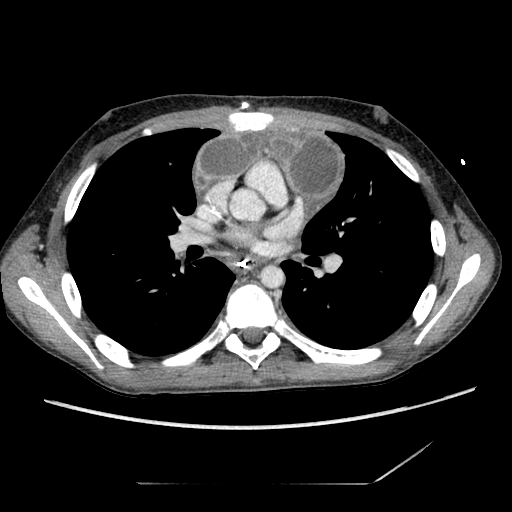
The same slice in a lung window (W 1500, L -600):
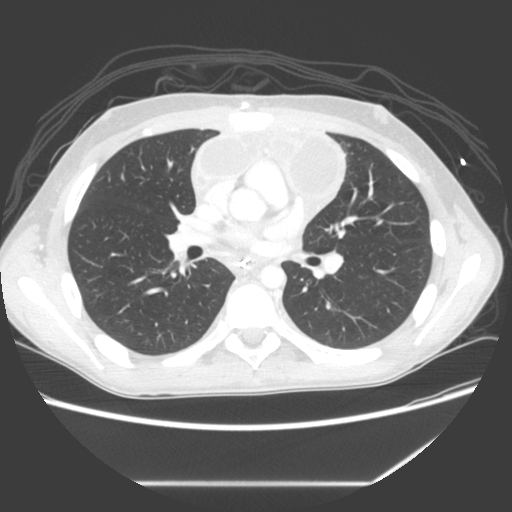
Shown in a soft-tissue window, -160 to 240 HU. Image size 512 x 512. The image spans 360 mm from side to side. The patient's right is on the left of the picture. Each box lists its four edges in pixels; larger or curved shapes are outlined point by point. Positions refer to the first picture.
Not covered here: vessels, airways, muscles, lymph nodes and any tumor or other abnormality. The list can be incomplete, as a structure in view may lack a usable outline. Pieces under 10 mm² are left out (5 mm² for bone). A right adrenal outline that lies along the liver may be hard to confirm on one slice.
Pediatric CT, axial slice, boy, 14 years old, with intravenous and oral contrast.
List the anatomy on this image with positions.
Vertebral canal: left=243, top=327, right=263, bottom=343. Right lung at outline (186, 128) (214, 130) (216, 134) (197, 148) (191, 164) (191, 185) (195, 195) (193, 210) (185, 215) (171, 206) (178, 223) (177, 228) (166, 236) (169, 249) (179, 264) (181, 274) (189, 266) (195, 268) (193, 262) (197, 260) (214, 258) (234, 279) (215, 318) (194, 343) (172, 353) (145, 355) (111, 337) (86, 312) (68, 260) (68, 233) (92, 179) (109, 158) (140, 138) with a hole (153, 287) (160, 290) (148, 294) (147, 291); left=187, top=246, right=201, bottom=260; area 120.0 cm². Left lung: outline (332, 134) (360, 138) (380, 150) (417, 187) (429, 211) (431, 269) (411, 312) (382, 339) (354, 349) (331, 347) (313, 339) (291, 319) (282, 302) (286, 285) (282, 263) (288, 260) (296, 262) (302, 268) (308, 268) (319, 280) (337, 272) (344, 261) (333, 250) (319, 255) (318, 264) (309, 265) (307, 259) (315, 254) (302, 248) (306, 225) (336, 197) (344, 181) (346, 153) with a hole (370, 175) (372, 176) (372, 196) (369, 198) (367, 193) with a hole (348, 215) (355, 215) (357, 219) (343, 228) (346, 232) (342, 237) (339, 238) (333, 228) (331, 232) (325, 230); area 99.8 cm². The heart is at outline (263, 156) (277, 163) (289, 187) (303, 200) (303, 224) (295, 246) (281, 255) (262, 257) (253, 251) (245, 235) (232, 232) (224, 236) (226, 241) (222, 244) (202, 240) (195, 230) (194, 213) (204, 193) (213, 184) (240, 175); area 36.8 cm². Thymus at outline (262, 131) (317, 131) (330, 139) (344, 160) (342, 178) (334, 195) (319, 204) (307, 200) (290, 185) (279, 162) (266, 153) (258, 155) (239, 173) (215, 179) (201, 191) (196, 190) (194, 164) (207, 142) (226, 133); area 33.8 cm². Esophagus at left=228, top=252, right=261, bottom=277; area 3.3 cm². Bone at outline (22, 277) (27, 277) (33, 280) (39, 286) (45, 298) (53, 308) (62, 317) (72, 331) (89, 348) (101, 366) (100, 368) (95, 364) (89, 355) (66, 333) (57, 320) (47, 310) (26, 297) (18, 284) (18, 280); left=61, top=274, right=80, bottom=317; outline (92, 166) (94, 167) (94, 169) (91, 178) (79, 200) (73, 215) (66, 220) (65, 206) (71, 189) (78, 178) with a hole (86, 177) (87, 180) (75, 201) (73, 199) (75, 197) (75, 194); outline (99, 335) (106, 336) (122, 346) (126, 350) (127, 359) (132, 365) (130, 367) (120, 365) (104, 355) (99, 350) (95, 342) (96, 338); outline (246, 285) (260, 288) (270, 299) (276, 318) (312, 342) (335, 350) (373, 348) (379, 350) (379, 355) (362, 364) (316, 362) (272, 325) (249, 325) (229, 328) (225, 336) (235, 334) (242, 347) (247, 350) (261, 348) (266, 336) (271, 332) (279, 339) (279, 344) (260, 361) (256, 369) (231, 351) (225, 338) (188, 364) (164, 364) (165, 360) (206, 339) (221, 321) (229, 328) (226, 316) (230, 296); left=230, top=112, right=272, bottom=130; outline (389, 151) (398, 154) (409, 162) (417, 174) (417, 180) (409, 177) (393, 161) (388, 154); outline (430, 285) (433, 285) (436, 289) (435, 298) (428, 314) (423, 321) (417, 325) (417, 321) (413, 315) (413, 312) (422, 293); outline (474, 254) (477, 254) (480, 260) (475, 275) (455, 293) (441, 315) (421, 340) (418, 343) (415, 343) (416, 339) (426, 325) (442, 308) (451, 296) (458, 283) (463, 263); left=431, top=221, right=445, bottom=255. Body surface (skin) at outline (174, 94) (331, 96) (373, 104) (387, 111) (416, 135) (443, 164) (497, 242) (501, 268) (482, 306) (469, 323) (435, 354) (395, 379) (360, 387) (239, 395) (121, 395) (97, 385) (43, 350) (13, 323) (2, 299) (1, 243) (68, 149) (100, 117) (120, 106).